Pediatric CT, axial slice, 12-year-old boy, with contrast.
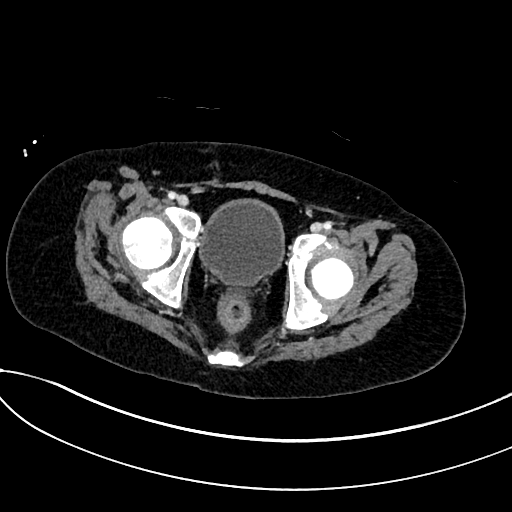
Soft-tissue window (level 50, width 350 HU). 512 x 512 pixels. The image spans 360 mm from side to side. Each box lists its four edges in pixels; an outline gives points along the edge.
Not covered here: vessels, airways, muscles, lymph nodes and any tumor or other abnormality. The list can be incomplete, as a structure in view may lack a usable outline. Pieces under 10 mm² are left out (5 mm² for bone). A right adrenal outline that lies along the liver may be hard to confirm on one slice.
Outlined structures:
The right femoral head is at left=122, top=216, right=172, bottom=269. Urinary bladder: outline (239, 198) (254, 198) (274, 208) (281, 220) (284, 235) (284, 258) (280, 267) (248, 287) (226, 284) (203, 264) (199, 255) (204, 229) (212, 214) (222, 204). Rectum: left=216, top=291, right=250, bottom=333. The left femoral head is at left=312, top=258, right=353, bottom=299. Other bones at outline (172, 207) (192, 212) (197, 215) (200, 221) (200, 228) (193, 240) (195, 247) (183, 276) (177, 307) (164, 303) (142, 285) (148, 280) (149, 275) (169, 267) (176, 260) (180, 252) (183, 235) (165, 212) (167, 208); left=208, top=352, right=241, bottom=365; outline (306, 234) (324, 236) (324, 240) (331, 246) (328, 248) (322, 242) (311, 251) (312, 256) (307, 261) (303, 278) (303, 282) (312, 297) (321, 305) (320, 311) (327, 318) (310, 327) (293, 329) (287, 326) (286, 321) (290, 297) (288, 264) (294, 254) (293, 246) (296, 239). Outer skin contour: outline (191, 141) (258, 146) (327, 166) (375, 186) (430, 225) (451, 250) (463, 279) (465, 316) (459, 337) (450, 352) (437, 365) (413, 379) (368, 391) (331, 397) (246, 401) (130, 371) (26, 320) (16, 309) (8, 290) (6, 250) (16, 216) (38, 181) (61, 162) (91, 150).